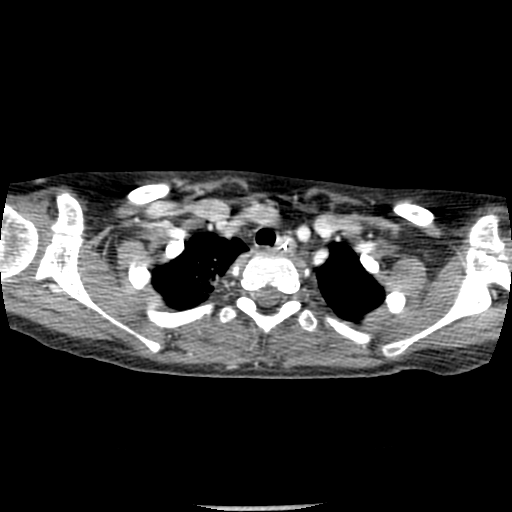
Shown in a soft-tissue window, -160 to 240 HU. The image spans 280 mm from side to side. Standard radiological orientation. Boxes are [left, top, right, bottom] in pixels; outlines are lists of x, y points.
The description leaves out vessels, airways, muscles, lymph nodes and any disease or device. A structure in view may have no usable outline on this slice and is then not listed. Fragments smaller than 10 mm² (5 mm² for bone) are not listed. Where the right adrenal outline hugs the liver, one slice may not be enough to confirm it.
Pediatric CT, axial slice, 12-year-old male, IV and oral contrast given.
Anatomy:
Spinal canal: [256, 287, 278, 307]
Right lung: outline 202,233 211,233 226,240 237,238 246,246 246,249 235,257 222,274 217,272 207,280 212,288 202,301 185,308 172,307 155,288 152,274 156,268 179,256 194,235; 11.8 cm²
Left lung: outline 332,243 343,243 349,246 365,271 383,289 384,296 381,303 357,320 348,320 338,316 327,304 318,286 316,272 330,255 329,247; 10.1 cm²
Esophagus: [280, 241, 289, 251]
Bones: [0, 205, 37, 279]; outline 66,193 78,203 81,209 83,229 80,237 82,241 78,248 76,266 83,288 94,304 133,333 112,322 67,292 53,291 55,288 51,286 57,286 58,283 51,276 40,279 35,277 40,261 46,248 52,243 51,240 55,233 52,226 59,217 58,196; [128, 262, 149, 289]; [129, 184, 167, 204]; [137, 335, 159, 351]; outline 204,305 208,305 210,307 208,313 203,314 199,318 174,327 158,325 151,320 149,314 151,306 154,307 153,309 156,312 176,313 191,310; [165, 229, 184, 258]; [220, 308, 235, 321]; outline 241,297 250,299 255,304 255,311 264,317 271,317 276,315 280,311 282,306 289,301 297,301 300,305 297,311 284,318 266,331 259,326 251,316 237,306 237,300; [241, 256, 299, 293]; [299, 310, 316, 330]; outline 329,318 343,324 356,332 365,335 366,340 362,344 358,343 355,340 340,333 329,323; outline 369,243 373,245 372,248 366,254 377,262 378,270 376,272 369,271 360,260 362,252 358,247 361,244; outline 490,215 497,221 497,236 504,248 499,251 483,247 476,249 494,258 502,252 506,256 504,259 496,260 507,265 508,289 495,281 487,282 484,285 490,297 490,304 485,310 456,318 413,341 395,357 386,356 382,348 422,332 443,318 454,306 468,274 465,265 468,250 472,247 469,241 470,232 480,219; [386, 291, 404, 313]; [395, 203, 432, 225]
Skin surface: outline 215,169 374,187 469,191 500,199 510,212 510,300 488,358 479,366 457,374 409,370 359,378 194,377 137,371 81,357 44,345 13,326 1,301 0,229 1,209 14,186 35,178 80,171